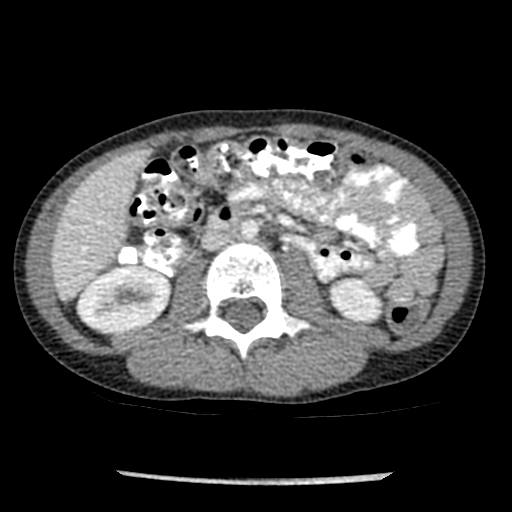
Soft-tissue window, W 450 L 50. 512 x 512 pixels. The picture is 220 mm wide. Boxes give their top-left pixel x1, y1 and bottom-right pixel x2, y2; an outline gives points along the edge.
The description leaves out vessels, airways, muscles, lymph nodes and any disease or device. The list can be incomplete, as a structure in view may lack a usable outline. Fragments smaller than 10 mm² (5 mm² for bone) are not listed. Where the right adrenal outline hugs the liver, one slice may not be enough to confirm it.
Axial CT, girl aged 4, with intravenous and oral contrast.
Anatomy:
Liver: outline [144, 149, 153, 151, 142, 163, 131, 188, 127, 201, 127, 226, 118, 254, 68, 301, 61, 301, 56, 289, 51, 249, 64, 206, 76, 188, 97, 169, 123, 154]
Duodenum: x1=207 y1=201 x2=241 y2=233
Small bowel: outline [364, 162, 378, 162, 409, 178, 424, 194, 439, 219, 445, 251, 435, 275, 433, 293, 393, 301, 388, 297, 387, 285, 375, 288, 356, 273, 344, 273, 324, 282, 300, 249, 279, 240, 281, 233, 309, 234, 312, 231, 309, 223, 279, 207, 231, 197, 227, 193, 234, 180, 249, 175, 274, 175, 333, 184, 348, 167]
Large bowel: outline [258, 134, 333, 140, 373, 158, 341, 167, 328, 181, 284, 173, 237, 177, 207, 207, 189, 254, 172, 277, 148, 265, 119, 260, 122, 246, 138, 244, 143, 238, 142, 231, 128, 217, 140, 172, 152, 158, 189, 143, 220, 142]; x1=386 y1=298 x2=433 y2=336
Right kidney: outline [128, 266, 153, 271, 167, 280, 170, 295, 165, 307, 153, 321, 139, 329, 111, 333, 92, 329, 78, 314, 77, 304, 80, 296, 89, 284, 106, 272]
Left kidney: x1=330 y1=281 x2=380 y2=321
Bone: outline [233, 243, 251, 244, 270, 256, 279, 274, 281, 309, 289, 317, 308, 325, 292, 336, 284, 331, 278, 337, 259, 337, 248, 346, 245, 356, 242, 356, 233, 340, 220, 335, 209, 336, 205, 327, 193, 330, 185, 326, 205, 322, 212, 315, 214, 308, 204, 286, 214, 259] with a hole [251, 295, 261, 298, 268, 311, 265, 319, 249, 332, 240, 333, 213, 315, 220, 300]
Body surface (skin): outline [280, 108, 334, 113, 387, 130, 428, 152, 462, 187, 479, 222, 485, 267, 474, 316, 453, 350, 430, 369, 404, 381, 297, 405, 141, 399, 100, 387, 52, 357, 35, 338, 23, 317, 13, 274, 20, 227, 30, 205, 47, 181, 88, 147, 152, 120, 197, 110]